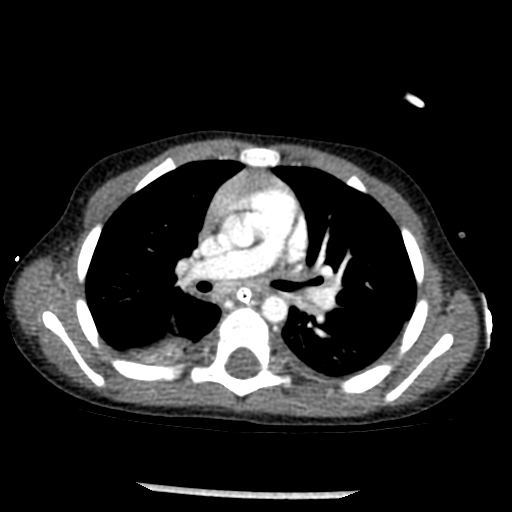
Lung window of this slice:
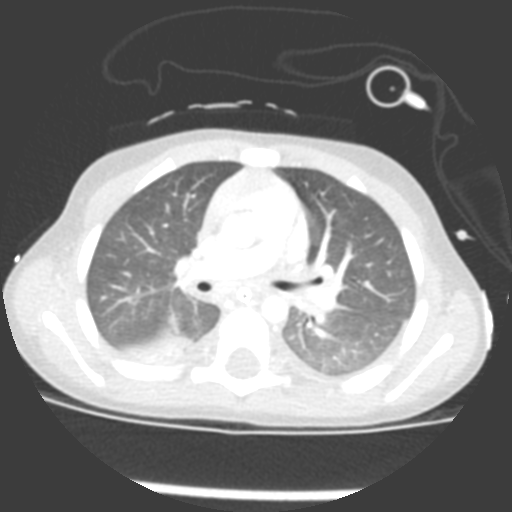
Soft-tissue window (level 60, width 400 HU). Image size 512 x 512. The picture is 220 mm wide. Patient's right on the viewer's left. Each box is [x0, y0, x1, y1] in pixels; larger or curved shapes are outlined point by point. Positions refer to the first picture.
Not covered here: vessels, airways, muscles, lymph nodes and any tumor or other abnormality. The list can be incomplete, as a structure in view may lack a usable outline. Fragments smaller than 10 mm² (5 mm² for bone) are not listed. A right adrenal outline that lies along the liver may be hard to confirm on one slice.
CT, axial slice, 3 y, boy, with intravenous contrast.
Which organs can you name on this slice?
Right lung, thymus, spinal canal, esophagus and left lung.
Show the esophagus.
At [231, 282, 259, 304].
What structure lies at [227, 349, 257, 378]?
Spinal canal.
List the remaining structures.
- Right lung: outline 211,160 237,162 241,167 213,192 195,237 195,246 175,261 171,288 177,289 194,305 203,302 216,307 219,315 215,324 204,333 187,333 181,329 178,315 171,307 166,325 151,339 118,346 112,344 99,331 86,292 90,264 106,224 127,200 155,180 185,164
- Thymus: outline 250,168 261,169 270,173 283,182 289,189 274,187 266,188 254,193 246,199 232,204 213,229 200,239 208,209 217,191 241,171
- Left lung: outline 281,166 312,168 332,176 375,201 399,231 413,274 415,299 411,313 395,336 369,362 351,359 350,353 355,354 356,351 328,331 332,313 343,307 337,297 346,287 343,278 353,256 351,249 349,246 345,249 335,268 326,262 330,239 328,225 315,259 308,261 310,233 307,213 292,187 276,173; outline 291,310 295,310 300,318 296,325 298,328 297,335 301,340 301,333 303,327 312,336 315,336 319,340 318,344 320,346 333,341 338,344 337,350 329,354 323,352 319,355 316,355 309,350 306,350 304,353 299,354 292,349 287,343 283,331 288,322
- Bones: outline 45,311 51,312 57,318 86,365 103,379 103,383 101,385 97,385 88,376 81,368 70,349 63,340 45,325 42,319 42,314; outline 78,300 82,300 89,311 97,332 97,346 91,343 81,328 76,310 76,303; outline 98,226 100,229 99,235 87,269 81,280 78,276 77,271 77,264 80,251 82,245 90,232; [113, 360, 177, 380]; outline 168,158 171,159 175,166 172,169 162,173 142,187 136,189 139,182 149,172; outline 242,306 249,307 257,313 267,326 269,347 267,370 275,376 289,380 239,395 219,382 194,381 192,371 194,368 208,368 214,362 220,340 220,327 233,310 with a hole 239,346 249,348 262,365 261,371 252,378 237,379 227,374 224,369 228,355; [241, 148, 277, 165]; outline 380,365 388,365 390,369 388,373 378,383 358,393 345,391 343,387 345,382 357,375; [347, 176, 365, 190]; outline 447,333 450,334 452,337 451,345 444,352 429,362 397,397 392,400 387,400 386,396 410,375 430,352 440,338; outline 422,300 427,304 427,313 425,321 415,341 408,349 402,352 401,347 404,333 418,303; outline 404,229 407,230 414,238 422,257 423,277 419,282 414,273 404,242 402,234 402,231
- Skin surface: outline 206,130 340,142 377,152 403,169 426,196 488,307 491,322 489,343 469,379 436,405 403,419 368,425 283,427 115,411 72,397 43,377 18,347 4,309 2,291 11,273 57,220 82,176 98,161 132,146